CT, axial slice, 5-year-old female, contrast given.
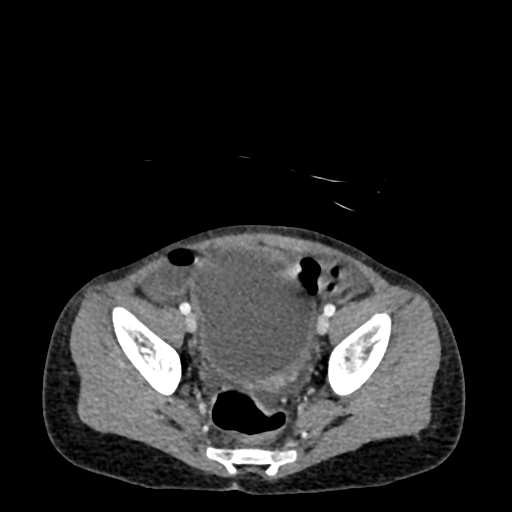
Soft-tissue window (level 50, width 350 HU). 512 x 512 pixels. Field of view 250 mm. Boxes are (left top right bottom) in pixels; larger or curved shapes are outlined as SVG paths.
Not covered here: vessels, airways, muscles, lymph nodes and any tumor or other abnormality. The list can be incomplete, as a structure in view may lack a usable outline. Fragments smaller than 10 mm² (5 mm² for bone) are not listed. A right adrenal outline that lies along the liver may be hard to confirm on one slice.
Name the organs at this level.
Large intestine, urinary bladder, rectum and uterus and cervix.
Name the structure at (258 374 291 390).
Uterus and cervix.
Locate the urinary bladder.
Outline M232 245L261 246L283 254L293 267L295 284L313 305L311 340L304 358L290 369L254 382L234 381L211 365L202 344L200 314L191 296L192 279L199 263L212 252Z.
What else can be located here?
Large intestine: outline M182 246L194 248L198 252L197 262L185 290L169 298H153L145 294L140 287L142 276L158 263L168 250Z; outline M305 254L314 256L324 263L332 261L340 263L347 270L348 280L353 286V294L351 297L346 301L338 302L327 296H311L304 292L297 282L296 260Z
Rectum: outline M228 387L244 390L264 405L283 410L287 414V422L283 429L273 439L256 444L240 441L216 429L210 421V404L218 392Z
Bones: outline M117 307L128 311L178 355L180 378L170 394H163L155 389L122 349L113 322V311Z; outline M208 448L230 451L251 449L268 452L277 450L281 453L294 451L295 458L292 461H287L280 464L277 467L275 473L272 475L266 472L271 465L270 463L253 462H232L231 465L235 469V471L231 473L221 462L207 455Z; outline M382 313L386 314L390 320V332L379 363L359 387L348 394L336 393L328 378L329 359L333 350L376 314Z
Skin surface: outline M239 224L292 226L330 236L409 277L433 298L455 337L465 385L461 433L455 447L442 462L423 473L387 485L305 495L255 496L141 487L83 469L55 448L43 418L42 380L52 331L71 297L87 282L109 270L199 232Z